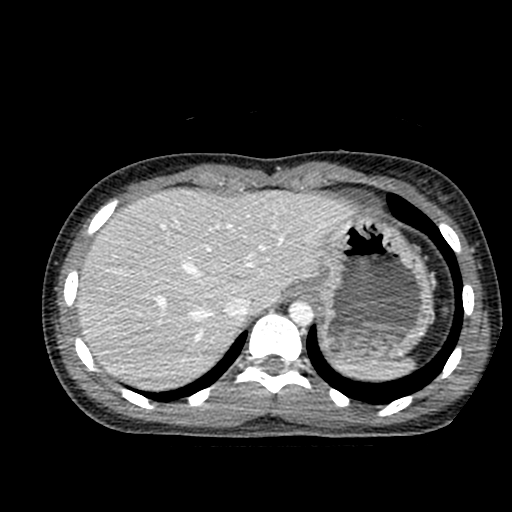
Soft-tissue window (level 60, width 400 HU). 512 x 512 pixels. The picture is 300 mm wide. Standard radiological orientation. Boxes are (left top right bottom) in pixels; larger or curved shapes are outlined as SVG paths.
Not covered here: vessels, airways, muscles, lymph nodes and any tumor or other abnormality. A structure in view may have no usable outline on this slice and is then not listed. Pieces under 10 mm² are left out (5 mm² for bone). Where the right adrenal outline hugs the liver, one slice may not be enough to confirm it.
Axial CT image, 13-year-old girl, with intravenous contrast.
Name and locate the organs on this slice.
| Organ or tissue | Where |
|---|---|
| Liver | outline M171 189L221 199L263 191L315 194L344 200L351 209L347 217L328 233L315 275L289 283L273 304L254 315L249 313L252 305L249 298L226 303L222 313L241 321L243 327L217 361L186 383L168 389L149 390L118 379L98 362L80 324L78 290L90 248L105 225L128 205Z |
| Right lung | outline M242 335L244 336V339L239 352L214 381L193 392L182 394L170 399H160L155 396L166 392L178 391L181 394L182 389L191 384L197 383L202 377L212 370L224 358L234 343Z |
| Spinal canal | (262 355 286 375) |
| Esophagus | (282 282 316 303) |
| Left lung | outline M391 194L398 196L424 215L451 249L461 280V324L451 352L433 378L405 395L389 401L375 402L347 395L318 372L308 354V336L311 331H314L321 357L338 376L357 384H387L411 376L428 365L448 340L456 315V286L444 254L427 233L403 221L392 212L388 202Z |
| Stomach | outline M352 212L381 219L397 229L417 251L427 270L432 302L430 322L420 341L398 359L329 360L320 347L321 258L331 232Z |
| Spleen | (331 358 417 381) |
| Left breast | outline M424 177L436 181L453 194V201L451 205H446L433 198L428 197L419 189L415 181L418 178Z |
| Bones | (63 271 78 305); outline M77 338H79L88 348L92 357L93 366L95 368L94 370L89 369L77 354L75 350V341Z; outline M115 200L117 202L111 215L94 232L90 234L88 232V228L94 216L104 206Z; outline M123 389L132 391L143 396L147 400V402L153 407L151 409H148L132 403L122 395Z; (188 388 210 406); outline M248 367L260 368L261 371L273 377L278 376L284 373L285 371L293 370L304 377L308 381L310 386L307 388L292 383L282 386L277 392H271L257 381H236L238 375Z; (249 313 301 364); (329 389 348 406); outline M407 396L411 397V401L405 407L389 415L379 414L384 408L395 400Z; outline M440 224H445L450 227L458 237L460 243V250L458 252L452 248L443 236L439 227Z; outline M456 348H459L461 350L460 359L449 375L446 377H442L444 366Z; (462 285 474 314) |
| Skin surface | outline M322 150L375 152L418 160L450 178L473 207L495 266L502 321L487 365L456 415L444 427L427 428L409 435L206 436L129 432L105 427L82 412L66 394L50 364L42 331L41 303L42 281L52 245L84 193L111 172L153 156L179 152H230L272 159Z |